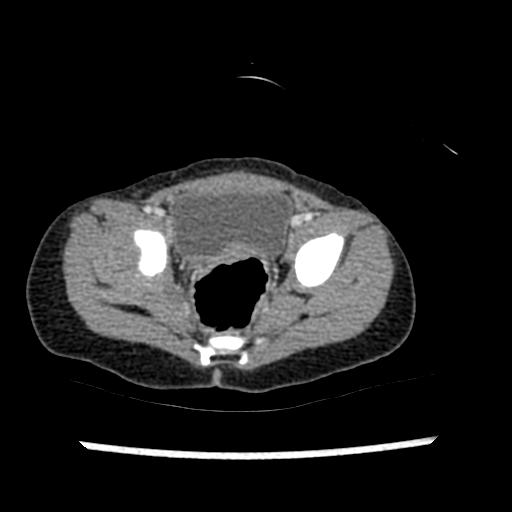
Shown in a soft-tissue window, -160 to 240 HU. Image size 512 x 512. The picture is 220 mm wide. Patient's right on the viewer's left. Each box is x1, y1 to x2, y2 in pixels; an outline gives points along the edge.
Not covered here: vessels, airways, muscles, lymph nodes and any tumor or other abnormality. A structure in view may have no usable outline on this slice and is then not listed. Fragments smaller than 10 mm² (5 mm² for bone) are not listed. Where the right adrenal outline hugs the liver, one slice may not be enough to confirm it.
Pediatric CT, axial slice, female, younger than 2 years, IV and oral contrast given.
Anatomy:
- Urinary bladder: outline [234, 193, 281, 194, 287, 199, 289, 213, 280, 250, 276, 254, 267, 254, 244, 241, 231, 241, 215, 253, 182, 257, 174, 242, 176, 204, 185, 199]; 11.5 cm²
- Rectum: outline [242, 256, 259, 257, 269, 269, 269, 288, 259, 314, 245, 331, 206, 334, 200, 328, 190, 301, 189, 282, 192, 274, 211, 262]; 9.5 cm²
- Bones: outline [137, 230, 149, 230, 157, 232, 163, 238, 166, 252, 165, 265, 161, 271, 153, 275, 147, 275, 143, 273, 140, 269, 142, 253, 141, 248, 136, 242, 134, 236]; outline [226, 335, 241, 338, 243, 340, 241, 346, 238, 349, 232, 351, 223, 349, 222, 353, 219, 349, 215, 348, 215, 353, 209, 356, 209, 363, 203, 364, 200, 359, 200, 351, 194, 346, 196, 344, 202, 348, 206, 348, 210, 345, 211, 338]; outline [331, 233, 340, 236, 343, 241, 341, 250, 331, 273, 323, 282, 315, 286, 303, 285, 297, 278, 295, 271, 295, 259, 297, 253, 301, 247, 310, 240]
- Skin surface: outline [224, 156, 255, 156, 284, 164, 352, 196, 387, 227, 405, 255, 415, 292, 415, 313, 403, 342, 384, 357, 364, 365, 263, 393, 222, 389, 150, 389, 51, 351, 40, 340, 32, 324, 26, 301, 26, 282, 36, 249, 57, 216, 90, 196, 171, 168]